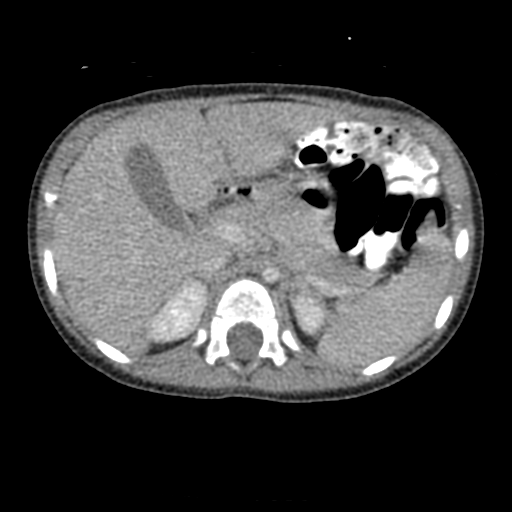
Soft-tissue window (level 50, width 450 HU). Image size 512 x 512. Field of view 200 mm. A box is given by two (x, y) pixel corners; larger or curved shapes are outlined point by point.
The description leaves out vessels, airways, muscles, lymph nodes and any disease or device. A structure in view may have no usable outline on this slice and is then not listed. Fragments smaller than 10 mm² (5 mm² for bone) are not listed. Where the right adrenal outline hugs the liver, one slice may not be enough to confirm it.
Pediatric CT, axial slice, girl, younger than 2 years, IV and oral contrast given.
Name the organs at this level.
Liver, gallbladder, right kidney, duodenum, pancreas, spinal canal, stomach, left adrenal gland, large intestine, left kidney, spleen and small intestine.
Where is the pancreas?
Outline (257, 202) (288, 204) (316, 216) (336, 252) (350, 265) (373, 274) (376, 277) (375, 283) (369, 289) (354, 294) (326, 292) (294, 267) (280, 238) (273, 231) (244, 220) (218, 224) (212, 220) (214, 215) (235, 205); about 8.8 cm² on this slice.
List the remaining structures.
- Liver: outline (268, 102) (312, 105) (341, 115) (300, 132) (280, 160) (265, 172) (254, 177) (217, 180) (206, 198) (196, 205) (183, 208) (179, 205) (164, 162) (150, 141) (134, 138) (124, 146) (120, 160) (123, 176) (147, 214) (167, 230) (215, 242) (223, 248) (204, 259) (193, 275) (182, 282) (149, 317) (144, 327) (149, 343) (144, 350) (129, 351) (97, 335) (69, 303) (57, 274) (54, 256) (59, 199) (64, 181) (77, 159) (96, 137) (131, 118) (192, 109) (203, 115) (215, 107); about 47.2 cm² on this slice
- Gallbladder: outline (137, 140) (151, 145) (163, 166) (179, 213) (179, 220) (174, 227) (166, 227) (159, 223) (140, 202) (127, 180) (123, 167) (124, 152) (129, 144); about 4.5 cm² on this slice
- Right kidney: outline (191, 280) (202, 282) (207, 290) (206, 303) (197, 326) (189, 334) (171, 341) (157, 342) (149, 338) (146, 333) (146, 326) (149, 320) (185, 282); about 3.7 cm² on this slice
- Duodenum: outline (221, 184) (232, 185) (232, 193) (235, 197) (235, 201) (232, 205) (223, 209) (207, 214) (202, 213) (199, 209) (211, 197) (214, 188); about 1.0 cm² on this slice
- Spinal canal: outline (240, 323) (252, 324) (257, 327) (261, 333) (261, 343) (258, 349) (249, 355) (239, 355) (233, 352) (227, 344) (226, 336) (228, 330) (232, 326)
- Stomach: outline (304, 181) (316, 181) (327, 187) (332, 203) (331, 219) (328, 220) (314, 211) (286, 201) (240, 198) (235, 194) (236, 187) (241, 184) (297, 183); about 3.2 cm² on this slice
- Left adrenal gland: (289, 281)-(300, 305)
- Large intestine: outline (342, 120) (389, 124) (410, 132) (429, 148) (439, 165) (439, 183) (447, 214) (447, 225) (443, 231) (402, 253) (398, 249) (398, 240) (415, 198) (410, 190) (390, 190) (383, 169) (376, 162) (362, 157) (311, 168) (299, 168) (293, 163) (290, 149) (301, 135) (318, 126); about 13.1 cm² on this slice
- Left kidney: outline (301, 290) (308, 290) (316, 293) (322, 298) (325, 306) (325, 325) (321, 332) (314, 336) (308, 335) (303, 332) (294, 316) (294, 298); about 1.9 cm² on this slice
- Spleen: outline (439, 235) (451, 243) (451, 270) (441, 300) (419, 334) (396, 351) (367, 363) (347, 365) (321, 358) (316, 347) (333, 304) (387, 286) (402, 273) (422, 242); about 13.8 cm² on this slice
- Small intestine: outline (353, 160) (376, 165) (381, 170) (388, 192) (412, 195) (394, 250) (386, 264) (375, 270) (364, 266) (362, 253) (352, 256) (340, 253) (330, 233) (335, 204) (331, 187) (324, 179) (324, 171); about 9.7 cm² on this slice
- Skeleton: (43, 249)-(56, 293); (96, 340)-(129, 362); outline (243, 279) (261, 285) (272, 302) (274, 317) (278, 325) (278, 343) (285, 358) (280, 365) (277, 365) (271, 357) (259, 355) (263, 344) (263, 333) (251, 321) (236, 322) (227, 330) (226, 345) (229, 350) (227, 355) (217, 357) (213, 363) (206, 360) (211, 341) (211, 323) (216, 315) (218, 303) (224, 292) (233, 283); (282, 330)-(298, 350); (363, 356)-(395, 375); (435, 296)-(452, 328); (455, 229)-(468, 258)
- Outer skin contour: outline (245, 81) (326, 85) (400, 100) (442, 125) (471, 167) (481, 197) (484, 222) (482, 257) (471, 301) (457, 330) (444, 347) (422, 367) (387, 387) (358, 397) (316, 402) (192, 398) (146, 391) (115, 381) (82, 360) (56, 331) (40, 302) (28, 255) (28, 204) (38, 166) (57, 135) (85, 110) (115, 98) (161, 87)